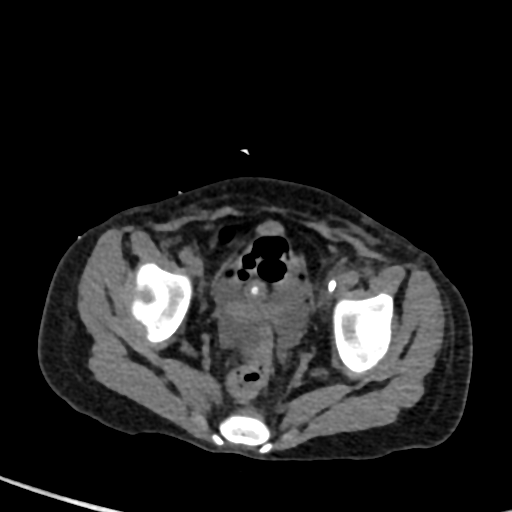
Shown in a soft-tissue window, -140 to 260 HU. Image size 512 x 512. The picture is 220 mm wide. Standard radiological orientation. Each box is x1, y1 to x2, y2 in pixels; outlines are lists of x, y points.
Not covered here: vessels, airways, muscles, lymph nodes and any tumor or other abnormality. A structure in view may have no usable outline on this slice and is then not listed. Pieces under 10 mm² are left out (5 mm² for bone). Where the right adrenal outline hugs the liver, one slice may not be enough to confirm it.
Transverse CT slice, 3-year-old female.
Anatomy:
| Label | Position |
|---|---|
| Small intestine | x1=217 y1=224 x2=237 y2=244; outline [268, 234, 282, 236, 295, 252, 303, 255, 307, 275, 304, 283, 291, 277, 275, 285, 270, 285, 259, 277, 252, 277, 245, 282, 239, 281, 238, 261, 241, 254, 255, 238]; 5.5 cm² |
| Large intestine | x1=222 y1=267 x2=236 y2=279 |
| Urinary bladder | x1=242 y1=279 x2=266 y2=301; x1=254 y1=220 x2=284 y2=233; 1.4 cm² |
| Rectum | outline [263, 323, 268, 323, 272, 330, 273, 355, 270, 375, 264, 388, 253, 399, 245, 403, 238, 403, 228, 393, 224, 379, 228, 372, 242, 365, 243, 360, 240, 350, 249, 346, 254, 341, 258, 327]; 4.3 cm² |
| Uterus and cervix | x1=224 y1=302 x2=282 y2=322; 1.8 cm² |
| Bones | outline [146, 264, 154, 264, 166, 272, 184, 276, 190, 287, 188, 305, 179, 325, 168, 337, 155, 342, 148, 338, 147, 327, 136, 318, 132, 310, 136, 300, 149, 304, 155, 299, 147, 286, 138, 288, 137, 275, 140, 268]; x1=214 y1=436 x2=221 y2=443; x1=220 y1=416 x2=269 y2=445; x1=261 y1=445 x2=269 y2=451; outline [382, 293, 392, 300, 390, 338, 387, 349, 371, 367, 360, 372, 353, 371, 343, 362, 336, 345, 334, 327, 336, 307, 343, 300, 364, 300] |
| Skin surface | outline [242, 176, 297, 182, 341, 198, 424, 251, 455, 286, 469, 315, 472, 364, 463, 412, 445, 439, 429, 447, 366, 460, 261, 461, 207, 451, 163, 435, 118, 431, 76, 410, 52, 389, 40, 367, 38, 333, 50, 282, 68, 248, 86, 231, 123, 210] |